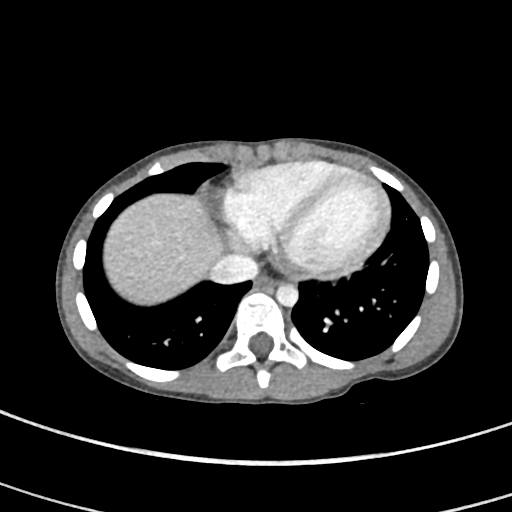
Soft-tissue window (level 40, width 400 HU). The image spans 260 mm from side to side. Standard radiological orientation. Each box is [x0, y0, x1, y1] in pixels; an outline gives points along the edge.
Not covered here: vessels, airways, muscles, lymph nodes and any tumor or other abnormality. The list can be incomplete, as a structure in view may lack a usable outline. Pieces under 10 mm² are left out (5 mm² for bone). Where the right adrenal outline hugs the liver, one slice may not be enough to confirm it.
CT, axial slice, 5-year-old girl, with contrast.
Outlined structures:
- Spinal canal: [252, 336, 271, 354]
- Right lung: outline 185,164 220,164 223,167 192,191 152,191 128,203 117,213 105,230 99,251 101,273 107,287 124,304 144,310 163,306 203,282 222,286 248,282 250,287 239,298 225,332 206,355 178,369 164,369 143,365 123,355 104,336 86,296 84,265 92,231 110,205 147,178 with a hole 164,337 172,339 167,348 162,344 150,345
- Left lung: outline 388,187 405,201 421,227 427,247 423,294 415,314 384,349 359,359 343,359 311,345 292,320 292,311 300,299 302,286 314,286 318,298 323,288 335,288 341,282 348,282 370,266 370,259 392,229 392,200 with a hole 391,251 394,255 386,265 381,268 375,263 with a hole 371,295 382,309 379,312 369,305 with a hole 325,315 335,325 323,334 321,319
- Heart: outline 302,160 328,162 360,172 380,186 389,203 389,225 384,237 358,268 340,277 290,279 265,260 235,251 224,237 214,203 214,188 223,177 239,170
- Esophagus: [255, 276, 275, 287]
- Liver: outline 159,194 195,198 218,231 223,251 201,277 182,291 165,300 141,305 126,299 116,290 104,268 103,249 109,230 127,209
- Skeleton: [73, 240, 85, 268]; outline 79,293 81,293 84,296 93,315 95,321 95,327 93,329 88,328 81,318 76,303 76,296; [93, 194, 112, 217]; outline 128,363 137,364 159,370 176,372 177,376 171,380 163,382 149,380 140,376 130,369 127,366; [149, 163, 162, 174]; outline 256,293 264,294 276,304 281,314 283,334 286,341 305,357 305,363 302,367 299,368 289,361 270,359 269,355 274,347 274,340 263,330 256,332 248,339 247,348 254,355 254,361 245,365 234,365 223,371 218,367 218,358 230,352 238,339 236,320 240,304 245,298; [257, 370, 269, 387]; outline 293,328 306,343 317,351 333,358 348,362 352,364 352,366 350,368 345,369 335,369 313,361 291,339 290,333; [371, 167, 402, 190]; [392, 316, 420, 351]; [421, 216, 435, 241]; [426, 261, 439, 293]
- Outer skin contour: outline 276,138 313,138 358,146 392,163 428,196 451,234 461,270 462,315 448,350 432,365 413,375 367,381 337,397 297,405 175,401 128,387 87,363 70,343 56,302 60,251 71,224 86,202 117,174 164,148 212,140